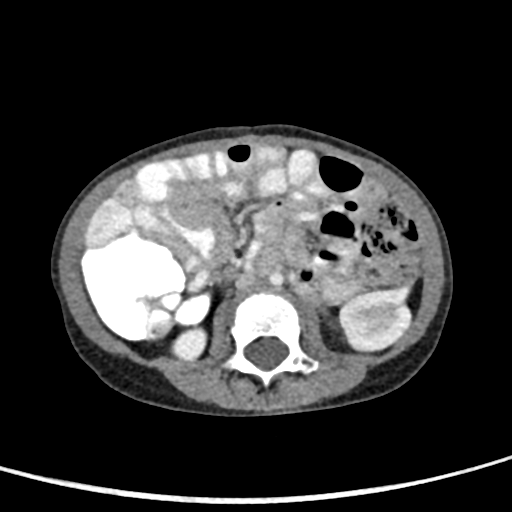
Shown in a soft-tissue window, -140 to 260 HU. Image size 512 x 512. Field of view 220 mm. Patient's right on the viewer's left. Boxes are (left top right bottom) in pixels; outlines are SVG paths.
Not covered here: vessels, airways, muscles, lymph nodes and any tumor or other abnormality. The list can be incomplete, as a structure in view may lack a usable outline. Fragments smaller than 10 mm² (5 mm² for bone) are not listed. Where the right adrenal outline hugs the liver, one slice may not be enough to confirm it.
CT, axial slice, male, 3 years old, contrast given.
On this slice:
The large bowel is at outline M128 178L133 180L139 193V199L131 207L133 221L146 239L165 245L178 261L187 280L184 294L188 297L212 292L202 321L195 325L177 324L158 340H128L110 329L88 295L80 268V257L93 214Z; outline M392 197L404 203L417 224L421 244L417 276L408 284L367 286L357 280L355 273L361 242V223L371 208Z; area 30.8 cm². The small bowel is at outline M246 142L285 146L290 151L302 148L336 154L359 165L383 185L389 194L373 204L359 221L360 240L354 258V277L366 289L340 305L320 304L310 301L302 293L295 273L284 262L273 266L263 278L242 272L240 266L252 238L249 216L271 203L266 199L244 203L231 211L229 221L233 228V242L228 260L211 273L203 289L188 294V276L176 255L167 244L144 235L134 219L132 210L140 201L141 194L133 174L138 168L162 158Z; area 50.2 cm². The right kidney is at outline M190 328L202 329L206 334V340L203 349L198 357L193 361H186L176 357L172 353V346L175 340L182 333Z; area 1.6 cm². The duodenum is at (214 266 238 287). The left kidney is at outline M401 288L408 289L405 304L411 314L410 323L405 331L383 349L354 350L349 345L340 322L341 308L359 294Z; area 6.5 cm². Bone: outline M261 293L279 296L295 310L299 326V348L306 356L317 362V367L311 372L281 371L275 373L266 384L257 374L222 367L237 351L236 340L232 333L237 308L247 298Z with a hole M258 335H276L290 349L289 355L269 372L258 369L242 354L243 347Z. The body surface (skin) is at outline M260 124L308 128L373 152L401 170L425 195L445 232L452 265L449 310L432 353L411 378L388 393L350 405L301 413L259 417L211 416L157 407L120 393L105 383L80 357L64 324L52 282L51 254L66 211L94 177L133 152L201 129Z.